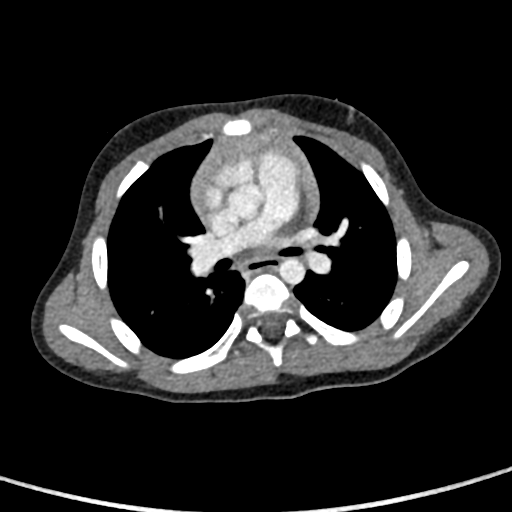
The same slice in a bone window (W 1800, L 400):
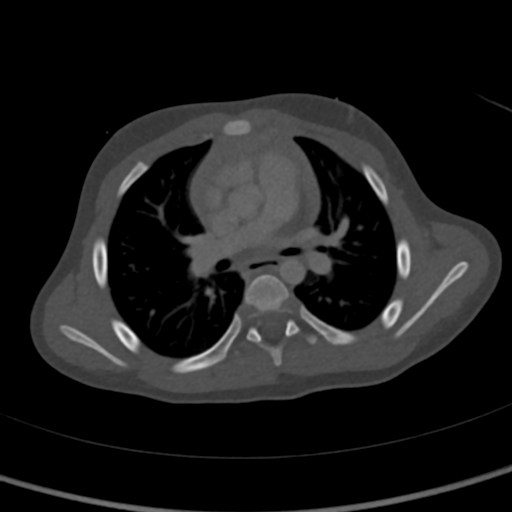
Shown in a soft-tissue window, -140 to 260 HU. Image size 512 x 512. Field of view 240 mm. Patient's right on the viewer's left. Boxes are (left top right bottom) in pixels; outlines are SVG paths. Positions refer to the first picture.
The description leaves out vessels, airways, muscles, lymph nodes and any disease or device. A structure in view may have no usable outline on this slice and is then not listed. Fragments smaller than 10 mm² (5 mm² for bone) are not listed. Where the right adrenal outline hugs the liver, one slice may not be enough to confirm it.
Transverse CT slice, male, 2 years old, contrast given.
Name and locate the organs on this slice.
Right lung at outline M206 141L210 142L209 149L188 185L189 203L203 231L181 236L179 240L186 246L185 252L190 258L189 273L194 279L207 278L219 261L228 260L229 268L243 280V295L229 325L210 347L187 357H169L146 346L116 309L108 284V234L122 197L158 158L178 148Z. Thymus: outline M262 130H272L286 135L304 155L317 186L318 209L316 215L311 217L304 205L299 165L283 152L267 150L228 161L213 172L204 189L202 198L204 216L200 218L191 201V185L214 141L221 137H242Z. The heart is at outline M268 152L283 154L296 164L300 176L299 207L290 221L265 243L251 249L231 247L208 227L206 189L211 178L224 165Z. The esophagus is at (246 259 279 271). Spinal canal: (260 312 284 339). Left lung: outline M300 137L322 144L356 170L381 203L391 224L395 242L393 289L375 318L357 329H342L326 322L294 292L310 273L328 279L332 277L336 260L329 250L342 248L343 238L350 227V218L345 213L336 227L328 217V232L317 225L322 194L312 164L297 142Z. Bones: outline M64 324L71 326L90 337L108 352L123 361L126 365L120 366L93 348L70 339L60 330L59 327Z; (92 238 107 288); outline M113 319L119 320L126 325L137 337L139 341V346L138 351L136 353L129 350L118 339L111 326V321Z; outline M139 161L143 162L147 166V168L118 196L117 192L120 184Z; outline M236 314L241 320V326L223 359L206 368L186 373H178L172 369V367L176 363L187 358L196 356L211 348L227 331L233 322Z; (224 120 250 135); (245 274 289 311); outline M251 327L256 329L261 337L260 342L263 345L273 348L281 347V363L279 365H276L274 363V359L268 350L256 342L246 338L248 331Z; (285 320 299 336); outline M301 306L311 315L328 326L349 333L353 335L356 339L348 344H333L329 342L301 317Z; (362 164 388 204); (381 298 403 328); outline M460 261H465L468 264V267L464 273L451 283L401 335L395 337V333L426 302L446 274L453 266Z; (397 239 411 279). The skin surface is at outline M274 94L323 96L362 112L391 139L432 202L478 224L491 235L499 252V273L493 290L475 316L440 349L384 381L325 389L287 399L176 403L89 385L51 365L34 341L32 312L40 291L64 252L84 183L106 143L126 125L159 110Z.